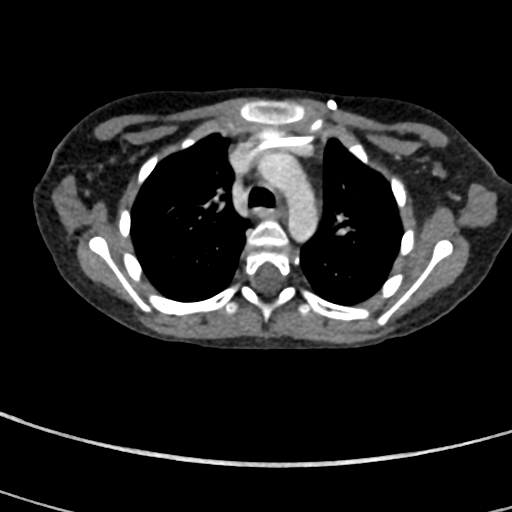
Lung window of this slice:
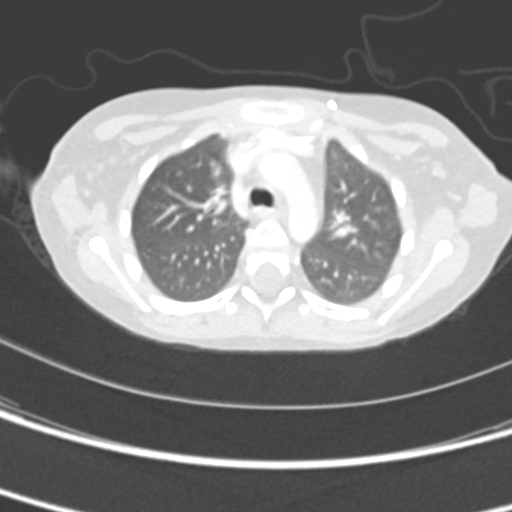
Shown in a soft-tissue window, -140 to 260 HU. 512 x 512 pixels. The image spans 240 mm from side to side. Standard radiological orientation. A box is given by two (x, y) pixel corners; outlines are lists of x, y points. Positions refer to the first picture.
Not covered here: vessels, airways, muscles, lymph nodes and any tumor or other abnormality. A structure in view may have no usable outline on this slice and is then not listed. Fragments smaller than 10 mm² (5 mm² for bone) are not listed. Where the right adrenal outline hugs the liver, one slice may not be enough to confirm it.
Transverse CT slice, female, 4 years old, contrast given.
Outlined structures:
- Right lung: outline (212, 134) (227, 142) (225, 161) (233, 178) (228, 189) (218, 185) (203, 203) (189, 203) (205, 212) (213, 208) (213, 212) (219, 214) (228, 204) (223, 196) (228, 195) (235, 213) (248, 223) (243, 230) (245, 240) (233, 274) (216, 293) (196, 301) (180, 301) (165, 295) (144, 270) (132, 238) (132, 209) (144, 183) (163, 160); area 28.6 cm²
- Vertebral canal: (254, 263)-(281, 296)
- Esophagus: (259, 210)-(279, 220)
- Left lung: outline (331, 140) (336, 140) (387, 183) (401, 225) (399, 247) (383, 282) (370, 295) (354, 303) (337, 303) (323, 297) (306, 276) (300, 262) (302, 249) (316, 235) (324, 220) (325, 157) with a hole (334, 210) (343, 210) (349, 215) (348, 222) (356, 231) (335, 238) (329, 229); area 22.2 cm²
- Bone: outline (95, 237) (100, 237) (105, 241) (111, 260) (137, 296) (149, 308) (148, 311) (144, 310) (131, 296) (109, 264) (98, 253) (90, 248) (89, 242) (92, 238); (119, 211)-(129, 236); (124, 254)-(140, 280); (139, 157)-(156, 181); outline (228, 289) (233, 289) (234, 291) (229, 299) (222, 306) (212, 310) (195, 311) (180, 315) (174, 313) (164, 313) (156, 308) (150, 300) (150, 297) (154, 295) (176, 302) (194, 303) (212, 298); (241, 101)-(303, 123); (242, 287)-(258, 303); outline (262, 252) (285, 256) (287, 258) (287, 265) (289, 269) (288, 272) (286, 274) (283, 274) (275, 264) (269, 260) (266, 260) (261, 263) (252, 274) (249, 274) (246, 270) (248, 264) (248, 257) (251, 255) (260, 254); (249, 221)-(286, 245); (278, 287)-(294, 303); outline (305, 292) (313, 294) (322, 300) (338, 306) (363, 309) (367, 312) (367, 315) (363, 318) (355, 318) (349, 320) (329, 317) (313, 309) (304, 295); (314, 121)-(319, 127); (350, 145)-(366, 161); outline (442, 240) (447, 240) (452, 245) (451, 252) (434, 265) (422, 282) (411, 293) (408, 298) (392, 312) (384, 323) (379, 323) (378, 320) (396, 304) (425, 271) (432, 259) (433, 251) (436, 244); (383, 275)-(401, 297); (392, 179)-(405, 206); (401, 230)-(413, 254)
- Body surface (skin): outline (236, 87) (284, 87) (381, 96) (431, 110) (453, 125) (498, 171) (510, 178) (510, 243) (501, 251) (480, 284) (448, 313) (417, 331) (368, 346) (344, 349) (223, 349) (156, 339) (116, 322) (73, 290) (56, 267) (34, 213) (33, 189) (38, 177) (68, 131) (89, 113) (109, 102) (156, 90)